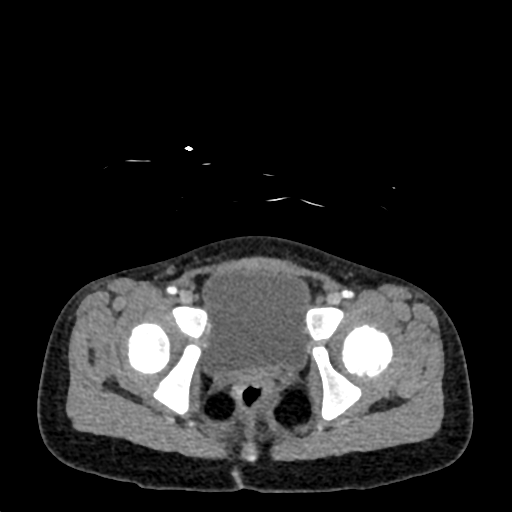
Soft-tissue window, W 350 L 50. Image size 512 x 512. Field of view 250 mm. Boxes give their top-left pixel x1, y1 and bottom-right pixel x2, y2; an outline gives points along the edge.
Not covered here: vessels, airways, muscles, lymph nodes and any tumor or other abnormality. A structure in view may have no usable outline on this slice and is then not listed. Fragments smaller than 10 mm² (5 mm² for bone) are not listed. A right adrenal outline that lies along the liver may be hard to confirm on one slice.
Pediatric CT, axial slice, 5-year-old female, contrast given.
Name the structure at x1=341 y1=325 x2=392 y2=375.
Head of the left femur.
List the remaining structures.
Head of the right femur: x1=128 y1=324 x2=169 y2=372
Bladder: outline [233, 271, 277, 272, 305, 283, 308, 289, 305, 311, 307, 355, 301, 368, 260, 369, 221, 376, 206, 372, 204, 352, 209, 318, 204, 286, 212, 276]
Rectum: x1=232 y1=379 x2=274 y2=423
Uterus with cervix: x1=237 y1=371 x2=268 y2=380
Remaining bones: outline [189, 345, 198, 347, 200, 353, 193, 368, 189, 383, 187, 409, 183, 413, 178, 413, 157, 399, 154, 396, 154, 393, 159, 387, 160, 382, 177, 365, 184, 353, 184, 350]; x1=173 y1=306 x2=206 y2=337; x1=306 y1=307 x2=343 y2=340; outline [315, 347, 323, 347, 327, 352, 331, 367, 360, 391, 359, 397, 351, 405, 331, 419, 325, 419, 322, 415, 323, 384, 322, 377, 313, 354]
Body surface (skin): outline [238, 236, 272, 236, 307, 244, 406, 280, 437, 301, 449, 316, 461, 341, 472, 398, 471, 434, 464, 450, 453, 462, 426, 475, 362, 490, 308, 494, 196, 493, 148, 489, 92, 475, 67, 465, 49, 450, 38, 425, 38, 386, 50, 334, 69, 299, 98, 278]